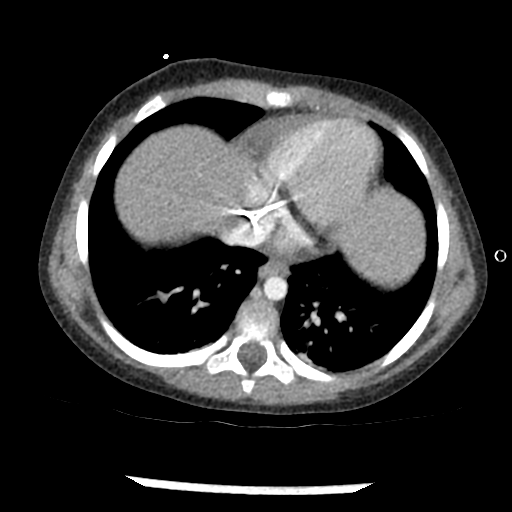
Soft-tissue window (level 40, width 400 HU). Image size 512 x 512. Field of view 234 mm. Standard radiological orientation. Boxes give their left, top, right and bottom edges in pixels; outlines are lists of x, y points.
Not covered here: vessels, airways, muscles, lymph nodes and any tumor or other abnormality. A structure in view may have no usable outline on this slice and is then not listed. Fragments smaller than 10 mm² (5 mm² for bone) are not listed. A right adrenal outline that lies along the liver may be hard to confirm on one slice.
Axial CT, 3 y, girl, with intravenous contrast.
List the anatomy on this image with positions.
| Label | Position |
|---|---|
| Right lung | outline (195, 98) (238, 102) (259, 108) (262, 113) (230, 137) (213, 125) (199, 121) (178, 121) (150, 131) (125, 154) (113, 176) (111, 210) (115, 222) (125, 245) (139, 254) (173, 252) (198, 242) (215, 240) (228, 248) (253, 250) (264, 260) (255, 270) (255, 282) (218, 337) (184, 351) (153, 351) (127, 337) (114, 324) (100, 301) (90, 267) (88, 215) (98, 177) (114, 149) (149, 116) with a hole (181, 283) (186, 288) (171, 296) (164, 306) (157, 300) (150, 300) (131, 312) (138, 301) (151, 295) (157, 287) (167, 290) with a hole (196, 285) (202, 290) (201, 298) (213, 303) (190, 318) (191, 290) |
| Left lung | outline (380, 129) (405, 147) (429, 189) (437, 236) (435, 272) (419, 314) (385, 352) (372, 359) (367, 357) (362, 365) (334, 370) (311, 357) (315, 338) (306, 338) (301, 348) (292, 348) (282, 331) (282, 313) (286, 298) (292, 292) (288, 281) (293, 267) (336, 258) (359, 286) (372, 294) (389, 298) (414, 281) (428, 257) (426, 213) (412, 196) (386, 176) (386, 146) with a hole (322, 285) (330, 286) (325, 294) (320, 295) (322, 305) (319, 312) (328, 334) (325, 336) (316, 328) (309, 329) (307, 333) (303, 330) (298, 332) (303, 320) (297, 315) (305, 309) (297, 304) (303, 301) (308, 305) (322, 290) with a hole (339, 303) (343, 308) (354, 304) (358, 308) (351, 315) (352, 334) (347, 331) (345, 323) (339, 326) (330, 317) |
| Heart | outline (287, 112) (329, 113) (357, 118) (376, 132) (383, 150) (377, 185) (331, 231) (329, 252) (298, 262) (248, 245) (230, 245) (221, 237) (242, 207) (251, 170) (249, 157) (231, 139) (260, 120) |
| Esophagus | left=258, top=262, right=284, bottom=279 |
| Liver | outline (180, 124) (208, 128) (243, 154) (249, 167) (241, 200) (217, 235) (202, 235) (169, 248) (146, 248) (118, 219) (113, 200) (114, 180) (122, 164) (142, 141) (159, 130); outline (386, 183) (416, 205) (426, 231) (421, 264) (405, 284) (392, 290) (380, 289) (363, 280) (331, 237) (359, 204) |
| Bones | left=75, top=201, right=87, bottom=262; left=93, top=136, right=115, bottom=174; outline (104, 322) (134, 346) (147, 352) (160, 355) (185, 354) (208, 347) (224, 336) (226, 340) (223, 345) (216, 349) (199, 364) (177, 367) (154, 366) (141, 362) (127, 354) (108, 334) (104, 327); left=134, top=96, right=164, bottom=121; outline (250, 320) (254, 324) (258, 326) (261, 324) (267, 329) (262, 339) (272, 344) (275, 354) (287, 366) (290, 367) (291, 365) (281, 353) (280, 346) (282, 342) (305, 364) (329, 376) (331, 379) (328, 381) (311, 379) (300, 375) (293, 369) (293, 378) (287, 383) (284, 383) (272, 374) (256, 375) (255, 373) (266, 362) (267, 350) (255, 338) (251, 338) (241, 344) (236, 354) (245, 374) (236, 373) (229, 369) (211, 373) (207, 365) (210, 358) (225, 351) (234, 339) (244, 332) (244, 324) (249, 323); left=242, top=380, right=253, bottom=392; left=267, top=92, right=289, bottom=105; outline (430, 302) (433, 303) (431, 315) (421, 333) (401, 355) (393, 361) (383, 365) (386, 357) (410, 330); outline (400, 131) (403, 131) (408, 135) (415, 142) (421, 151) (426, 163) (426, 174) (421, 169) (401, 139); left=437, top=205, right=449, bottom=267 |
| Skin surface | outline (196, 58) (333, 76) (381, 88) (413, 107) (441, 140) (457, 173) (485, 251) (486, 287) (476, 315) (453, 345) (426, 371) (395, 393) (365, 407) (330, 414) (271, 416) (198, 407) (141, 389) (110, 374) (76, 346) (52, 314) (40, 286) (40, 244) (54, 196) (82, 136) (102, 108) (124, 89) (168, 64) |